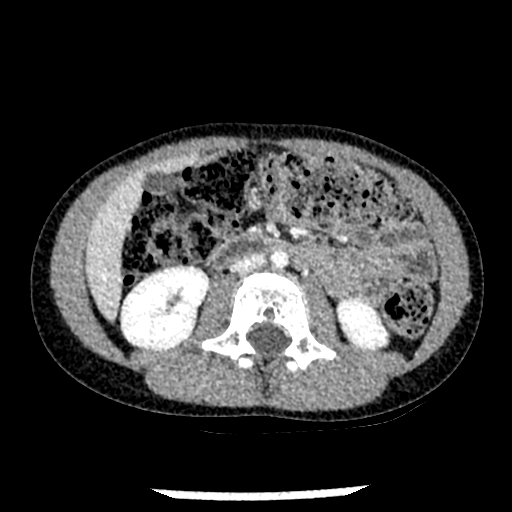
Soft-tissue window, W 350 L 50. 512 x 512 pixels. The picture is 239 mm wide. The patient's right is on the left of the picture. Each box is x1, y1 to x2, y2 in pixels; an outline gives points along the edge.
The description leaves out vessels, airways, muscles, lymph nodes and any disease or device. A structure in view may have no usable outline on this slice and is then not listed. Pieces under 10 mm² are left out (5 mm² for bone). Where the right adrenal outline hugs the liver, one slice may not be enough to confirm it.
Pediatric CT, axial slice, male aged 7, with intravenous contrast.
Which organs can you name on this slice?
Liver, duodenum, small intestine, large intestine, right kidney and left kidney.
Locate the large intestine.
Outline [240, 146, 270, 153, 329, 154, 363, 165, 391, 180, 411, 199, 416, 209, 415, 218, 387, 223, 379, 231, 347, 221, 323, 224, 297, 218, 285, 207, 266, 208, 258, 186, 250, 181, 247, 186, 250, 211, 241, 220, 243, 229, 212, 250, 208, 266, 176, 264, 162, 267, 141, 277, 125, 290, 121, 279, 122, 244, 128, 217, 138, 204, 144, 176, 151, 172, 172, 174, 220, 150]; x1=382 y1=278 x2=434 y2=338; 50.9 cm².
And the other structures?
Liver: outline [185, 157, 197, 159, 169, 172, 146, 171, 141, 178, 136, 202, 125, 220, 119, 249, 120, 299, 113, 325, 98, 309, 86, 281, 85, 254, 94, 220, 110, 197, 136, 171, 154, 162]; 10.5 cm²
Duodenum: outline [240, 234, 253, 234, 282, 240, 291, 244, 292, 247, 289, 251, 276, 249, 266, 255, 259, 251, 255, 251, 223, 268, 216, 269, 212, 264, 212, 256, 214, 252, 223, 243]; 3.3 cm²
Small intestine: outline [280, 209, 285, 210, 295, 219, 307, 220, 316, 224, 323, 231, 274, 221, 268, 219, 265, 216, 266, 211]; outline [412, 222, 423, 224, 429, 232, 437, 256, 437, 279, 421, 281, 408, 276, 399, 277, 388, 286, 376, 306, 356, 297, 333, 299, 313, 270, 296, 269, 290, 261, 290, 251, 306, 242, 361, 250, 362, 246, 354, 238, 330, 229, 338, 223, 359, 226, 378, 234, 387, 225]; 18.0 cm²
Right kidney: outline [182, 266, 197, 268, 208, 279, 207, 291, 196, 307, 196, 320, 190, 334, 180, 344, 169, 349, 148, 350, 132, 345, 120, 329, 124, 298, 143, 279, 168, 268]; 12.2 cm²
Left kidney: x1=336 y1=299 x2=388 y2=350; 4.2 cm²
Bones: outline [259, 273, 283, 276, 296, 286, 304, 302, 309, 331, 318, 343, 335, 353, 332, 359, 316, 358, 304, 369, 297, 367, 291, 370, 287, 363, 295, 360, 286, 355, 285, 351, 292, 337, 281, 324, 272, 320, 255, 321, 245, 333, 254, 353, 242, 353, 233, 359, 227, 354, 202, 347, 202, 342, 220, 336, 228, 328, 237, 290, 248, 277]; x1=238 y1=358 x2=251 y2=367
Skin surface: outline [209, 122, 302, 123, 347, 130, 404, 154, 447, 187, 467, 216, 477, 240, 483, 270, 483, 300, 477, 329, 465, 355, 440, 385, 399, 409, 351, 421, 304, 422, 261, 416, 186, 417, 145, 411, 111, 400, 74, 379, 55, 361, 38, 332, 30, 295, 34, 250, 51, 210, 81, 175, 106, 158, 163, 132]